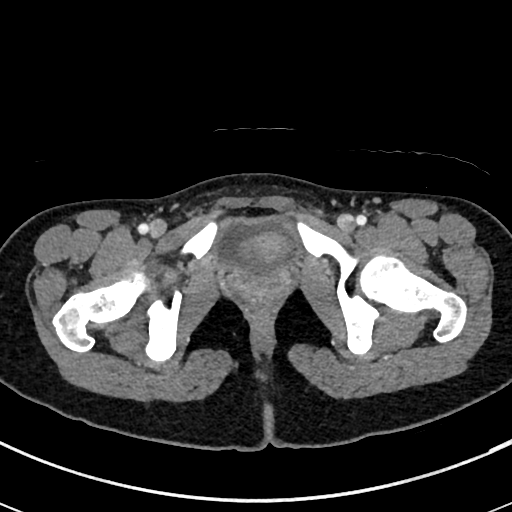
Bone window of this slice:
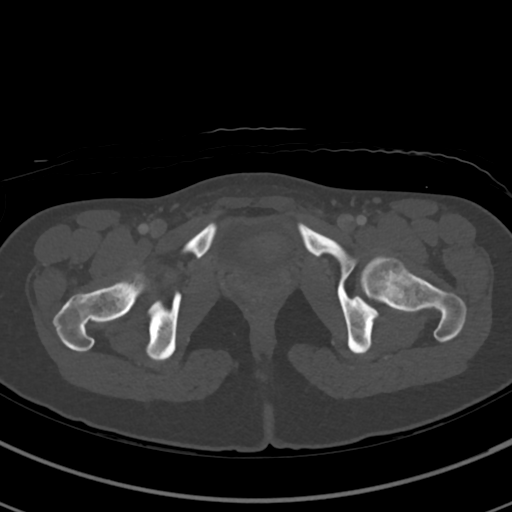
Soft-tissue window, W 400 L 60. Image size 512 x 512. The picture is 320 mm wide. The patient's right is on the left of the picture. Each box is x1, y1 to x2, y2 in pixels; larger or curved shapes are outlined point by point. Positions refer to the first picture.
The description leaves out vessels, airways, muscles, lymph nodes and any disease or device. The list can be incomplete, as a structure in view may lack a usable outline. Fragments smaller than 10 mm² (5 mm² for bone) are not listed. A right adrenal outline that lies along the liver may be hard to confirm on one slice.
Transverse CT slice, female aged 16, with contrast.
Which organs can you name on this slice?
Bladder, uterus with cervix, upper right femur and upper left femur.
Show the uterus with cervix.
At x1=225 y1=263 x2=293 y2=299; x1=238 y1=229 x2=288 y2=263.
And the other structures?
- Bladder: outline [274, 214, 286, 216, 295, 226, 302, 246, 300, 254, 295, 259, 269, 275, 252, 273, 239, 265, 228, 266, 214, 262, 211, 247, 218, 233, 220, 222, 224, 218, 232, 216, 254, 218] with a hole [267, 228, 277, 228, 286, 234, 290, 241, 288, 253, 277, 262, 269, 265, 255, 264, 241, 257, 236, 247, 238, 241, 248, 234]
- Upper right femur: outline [133, 269, 140, 269, 153, 279, 155, 292, 140, 294, 131, 311, 118, 320, 110, 323, 90, 321, 86, 325, 86, 332, 95, 339, 95, 343, 89, 351, 76, 352, 66, 347, 51, 322, 57, 310, 72, 295, 109, 285]
- Upper left femur: outline [378, 256, 396, 258, 416, 276, 462, 298, 467, 306, 467, 314, 460, 332, 450, 340, 440, 342, 433, 335, 442, 314, 437, 309, 426, 307, 407, 312, 366, 296, 360, 285, 360, 273, 370, 260]
- Remaining bones: x1=146 y1=291 x2=181 y2=361; outline [210, 222, 213, 222, 216, 225, 216, 232, 208, 250, 200, 258, 197, 258, 192, 252, 182, 251, 185, 244]; outline [300, 222, 335, 240, 350, 257, 356, 260, 353, 269, 344, 281, 345, 292, 350, 298, 358, 295, 378, 313, 373, 321, 371, 345, 363, 354, 355, 354, 347, 345, 346, 324, 337, 296, 337, 288, 341, 277, 340, 263, 331, 254, 323, 253, 317, 257, 306, 249, 297, 227]
- Body surface (skin): outline [247, 172, 282, 174, 348, 190, 453, 196, 478, 205, 509, 228, 510, 386, 433, 423, 346, 445, 315, 449, 269, 447, 256, 451, 209, 451, 171, 447, 96, 429, 37, 405, 1, 385, 0, 246, 18, 227, 34, 215, 62, 204, 105, 198, 153, 198, 210, 178]